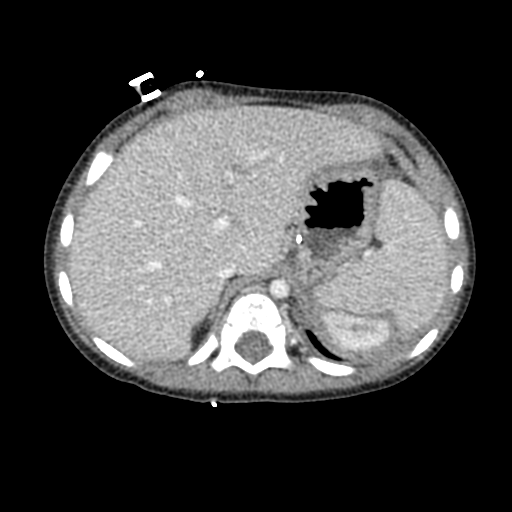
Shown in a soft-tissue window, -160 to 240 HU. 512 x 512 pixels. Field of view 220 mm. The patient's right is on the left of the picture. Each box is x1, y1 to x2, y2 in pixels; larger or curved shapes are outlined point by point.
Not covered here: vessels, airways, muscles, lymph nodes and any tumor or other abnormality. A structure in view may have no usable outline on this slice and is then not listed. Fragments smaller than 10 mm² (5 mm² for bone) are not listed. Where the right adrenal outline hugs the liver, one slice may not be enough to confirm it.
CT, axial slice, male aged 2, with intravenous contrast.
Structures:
[{"structure": "spinal canal", "location": ["x1=236 y1=330 x2=269 y2=361"]},
{"structure": "liver", "location": ["outline [236, 105, 308, 109, 351, 120, 378, 137, 386, 161, 332, 164, 311, 174, 303, 184, 291, 220, 285, 228, 275, 264, 264, 274, 237, 273, 219, 278, 205, 316, 191, 331, 188, 353, 172, 362, 131, 357, 90, 327, 74, 296, 69, 258, 82, 204, 117, 155, 144, 131, 184, 112]"]},
{"structure": "spleen", "location": ["outline [388, 179, 404, 182, 420, 193, 441, 226, 447, 251, 448, 277, 443, 302, 427, 324, 412, 332, 400, 330, 390, 313, 361, 313, 322, 307, 313, 297, 313, 291, 341, 267, 370, 247, 381, 246, 382, 242, 376, 237, 376, 227, 381, 188]"]},
{"structure": "stomach", "location": ["outline [344, 165, 366, 165, 379, 176, 371, 241, 313, 285, 302, 289, 281, 259, 287, 229, 296, 216, 309, 179, 324, 168]"]},
{"structure": "right adrenal gland", "location": ["outline [222, 278, 225, 281, 215, 313, 212, 320, 210, 321, 208, 319, 208, 314]"]},
{"structure": "left adrenal gland", "location": ["x1=297 y1=294 x2=316 y2=325"]},
{"structure": "left kidney", "location": ["x1=319 y1=311 x2=391 y2=352"]},
{"structure": "skeleton", "location": ["x1=59 y1=272 x2=72 y2=304", "x1=60 y1=214 x2=73 y2=245", "x1=86 y1=152 x2=112 y2=184", "x1=94 y1=338 x2=132 y2=366", "x1=188 y1=335 x2=217 y2=365", "outline [248, 294, 261, 294, 274, 304, 280, 322, 284, 326, 283, 346, 289, 363, 285, 367, 269, 366, 254, 374, 237, 365, 230, 365, 218, 371, 212, 366, 212, 363, 221, 350, 222, 329, 233, 305] with a hole [248, 329, 258, 329, 264, 332, 274, 347, 268, 356, 253, 365, 244, 360, 233, 348, 241, 333]", "x1=310 y1=358 x2=352 y2=375", "x1=410 y1=329 x2=437 y2=356", "x1=444 y1=208 x2=459 y2=238", "x1=451 y1=266 x2=463 y2=292"]},
{"structure": "outer skin contour", "location": ["outline [187, 81, 223, 81, 268, 88, 360, 94, 396, 110, 430, 141, 447, 165, 465, 202, 474, 238, 475, 273, 469, 302, 461, 320, 444, 345, 420, 369, 388, 387, 338, 399, 295, 403, 203, 403, 161, 395, 116, 379, 91, 363, 72, 343, 54, 312, 44, 275, 46, 231, 58, 194, 81, 154, 110, 121, 141, 101, 146, 103, 168, 87]"]}]